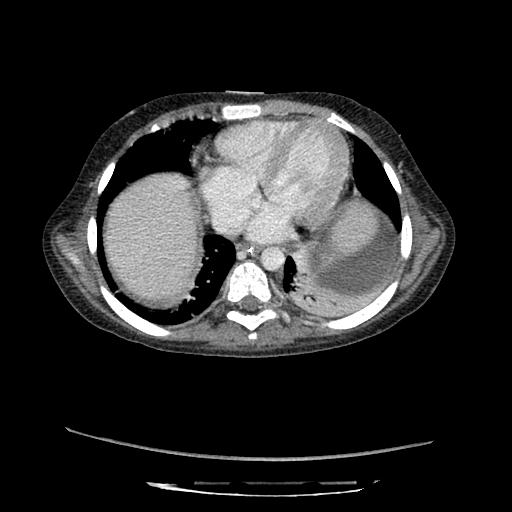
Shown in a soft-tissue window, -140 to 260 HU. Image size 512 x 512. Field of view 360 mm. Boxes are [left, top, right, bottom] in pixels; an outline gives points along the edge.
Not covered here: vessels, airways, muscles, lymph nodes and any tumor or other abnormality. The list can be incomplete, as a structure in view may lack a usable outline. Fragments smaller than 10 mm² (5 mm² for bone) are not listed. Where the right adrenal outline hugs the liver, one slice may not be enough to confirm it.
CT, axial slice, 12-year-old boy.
Outlined structures:
[{"structure": "right lung", "location": ["outline 195,119 209,120 211,124 191,145 187,158 188,170 186,172 178,169 151,171 128,181 112,198 99,221 100,197 117,163 127,150 143,136 159,131 165,133 176,122 186,120 192,122", "outline 100,250 105,261 106,270 113,284 112,285 108,282 104,274 99,259", "outline 211,235 221,236 232,244 235,258 215,297 200,312 192,313 189,318 178,323 156,323 143,317 123,301 126,298 148,312 174,312 184,302 187,303 194,300 195,297 192,291 197,287 196,279 208,258 204,239"]},
{"structure": "liver", "location": ["outline 159,172 177,172 185,179 193,201 198,246 193,270 184,288 170,299 151,301 133,294 117,276 108,253 106,231 112,206 121,192 133,182", "outline 357,202 365,203 373,208 373,212 377,218 377,229 375,234 369,244 359,251 336,251 330,244 331,230 340,214"]},
{"structure": "heart", "location": ["outline 276,116 323,120 342,133 349,151 349,168 343,189 322,222 301,239 267,244 222,235 212,225 200,195 195,154 209,138 225,128 252,119"]},
{"structure": "spinal canal", "location": ["outline 248,295 253,296 258,300 258,306 256,309 251,311 240,307 240,301 245,296"]},
{"structure": "esophagus", "location": ["outline 245,244 255,245 259,250 259,256 257,258 246,257 242,251 243,246"]},
{"structure": "left lung", "location": ["outline 288,258 290,258 293,261 295,271 288,286 285,287 284,265", "outline 355,138 364,142 376,155 395,191 401,217 401,225 398,228 389,216 365,197 356,186 353,175 353,144"]},
{"structure": "bones", "location": ["outline 92,218 95,221 96,227 96,245 93,251 90,250 87,242 88,223", "outline 112,163 114,166 111,175 102,190 98,192 98,185 100,179 104,171", "outline 102,288 105,288 131,312 151,324 165,330 167,333 163,336 152,335 128,323 119,316 107,302 102,293", "outline 244,105 259,106 259,114 251,117 229,119 223,116 223,109 226,106", "outline 265,310 271,310 274,312 274,317 266,319 252,330 241,323 231,320 227,317 227,314 232,311 235,311 242,315 257,315", "outline 246,262 253,263 265,275 267,281 267,289 270,294 269,298 266,301 262,301 259,299 250,290 246,295 237,301 232,301 228,298 228,293 230,291 229,279 234,273 236,267", "[249, 333, 256, 338]", "outline 333,113 346,122 353,130 350,131 328,121 327,119", "outline 394,283 396,286 391,297 386,304 374,315 353,327 343,329 330,327 329,324 331,322 351,315 365,307", "outline 385,163 390,166 396,175 401,189 399,192 393,186 384,168", "outline 405,216 409,218 412,232 411,248 407,256 405,256 401,251 401,231 402,223"]},
{"structure": "skin surface", "location": ["outline 230,90 338,94 375,111 393,127 447,210 455,232 453,251 445,271 421,306 384,331 348,345 275,357 224,357 163,351 129,341 92,324 70,304 48,267 42,238 48,219 71,189 96,141 116,120 156,98 185,92"]}]